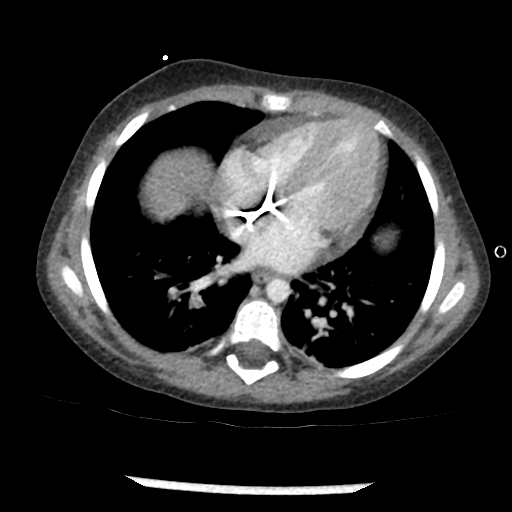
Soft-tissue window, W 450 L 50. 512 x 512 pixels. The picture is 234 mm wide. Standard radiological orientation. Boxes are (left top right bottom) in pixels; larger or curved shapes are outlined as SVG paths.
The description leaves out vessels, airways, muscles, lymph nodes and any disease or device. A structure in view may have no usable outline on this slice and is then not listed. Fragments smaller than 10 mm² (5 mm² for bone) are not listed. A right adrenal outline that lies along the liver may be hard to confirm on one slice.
Pediatric CT, axial slice, girl aged 3, with intravenous contrast.
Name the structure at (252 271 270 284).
Esophagus.
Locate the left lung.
Outline M295 281L298 282L304 288V291L312 300L311 304H304L301 306L299 310L301 316L309 324L312 331L308 338L301 344H299L296 339L293 341L284 332V329L282 327V314L284 309L289 302H297L301 296L300 290L293 285Z; outline M391 143L415 169L431 211L433 253L427 284L407 324L388 345L362 361L331 367L310 347L317 340L328 339L331 332L345 343L341 332L331 321L344 316L347 329L352 334H359L355 321L369 312L359 313L357 304L374 308L378 304L350 290L360 281L358 279L345 284L344 297L338 295L341 285L334 276L341 263L331 267L326 278L320 270L356 247H362L369 257L376 260L393 258L408 235L402 221L389 213L387 207L377 218L390 169Z; area 25.4 cm².
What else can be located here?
- Right lung: outline M197 102H221L255 112L260 118L247 128L243 124L221 155L195 141L160 149L139 172L129 199V210L133 218L154 228H164L185 218L194 222L206 220L219 236L238 248L227 259L217 253L213 264L204 268L205 272L200 275L195 272L187 279L186 273H179L175 268L171 273L147 264L153 282L184 279L166 289L162 304L170 305L165 317L170 320L186 296L185 304L191 316L182 334L195 328L192 322L194 313L208 308L203 292L213 286L219 290L231 280L245 277L249 279V288L235 308L229 324L220 333L189 343L183 349H157L141 341L122 324L104 292L92 252V217L106 171L119 150L143 126Z; area 41.1 cm²
- Liver: outline M180 146L202 148L215 163L208 186L207 209L199 214L184 212L168 221L158 223L149 219L140 207L139 184L149 165L160 153Z; (371 226 400 253); area 10.8 cm²
- Heart: outline M295 114L338 115L368 125L385 142L387 169L379 201L356 242L336 258L288 276L249 263L242 246L218 227L210 207V191L220 163L238 137L267 120Z; area 46.0 cm²
- Bone: (62 267 81 295); outline M84 238L89 246L97 278L105 299V311L98 305L92 295L83 270L81 259V244Z; (85 161 105 207); outline M144 113H147V115L142 124L127 139L117 145L116 140L124 128L134 118Z; outline M232 354L235 356L238 362L237 364L242 369L261 370L268 362L271 361H274L277 364V369L248 384L228 364L227 357Z; (231 301 278 350); (265 95 288 109); outline M397 346L401 347L394 357L382 367L372 373L353 378L342 377L338 374L352 366L374 358Z; (374 121 390 134); outline M418 159L427 168L436 190L437 211L435 213L418 171Z; outline M440 242L443 245L444 249V268L442 278L433 301L429 307L424 310L422 309V302L430 280L436 250Z; (439 282 464 312)
- Body surface (skin): outline M191 59L218 60L269 72L337 79L377 88L413 107L438 136L487 250L489 288L483 307L468 330L441 357L404 386L375 401L337 410L273 414L205 407L116 377L81 350L51 314L37 281L38 247L56 194L84 135L101 110L125 89L168 64Z